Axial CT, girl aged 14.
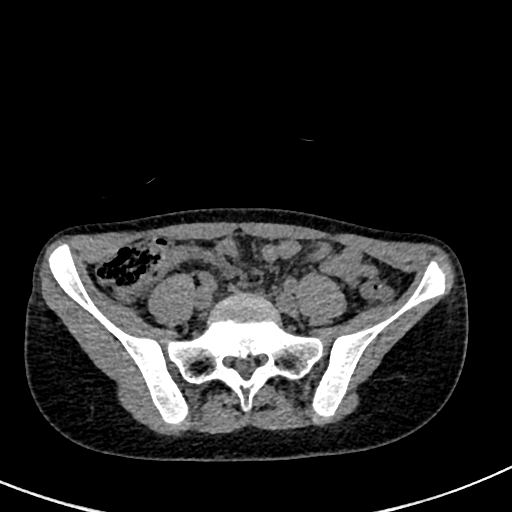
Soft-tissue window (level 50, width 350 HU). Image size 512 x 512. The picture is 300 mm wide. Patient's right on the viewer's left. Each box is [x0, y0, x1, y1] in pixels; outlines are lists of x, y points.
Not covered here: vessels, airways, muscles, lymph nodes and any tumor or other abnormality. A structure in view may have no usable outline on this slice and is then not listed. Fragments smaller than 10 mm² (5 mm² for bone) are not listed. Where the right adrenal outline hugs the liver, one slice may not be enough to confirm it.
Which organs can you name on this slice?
Large intestine and small intestine.
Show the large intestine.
Outline 148,237 164,237 169,240 168,270 142,299 134,302 121,301 98,283 94,274 94,266 116,248; [360, 280, 394, 303].
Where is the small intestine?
Outline 228,236 233,237 237,247 238,256 231,257 225,254 223,255 233,266 242,270 239,275 227,279 213,264 198,259 183,261 172,270 169,270 171,264 172,246 180,244 194,244 205,248 211,248; [262, 239, 303, 263]; outline 317,240 330,244 336,254 341,254 346,246 359,249 363,253 361,262 363,264 375,265 378,268 379,276 377,278 369,278 359,275 358,277 361,280 360,283 351,289 339,277 322,273 317,268 319,264 318,261 309,262 306,259 306,255 312,249 310,244.
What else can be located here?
Bones: outline 63,245 68,247 81,284 98,311 124,333 136,338 153,340 160,347 167,372 187,407 187,412 180,421 170,423 164,419 153,402 138,365 121,341 72,298 55,278 49,258; outline 228,320 237,324 272,321 287,334 319,340 321,355 296,378 281,373 270,375 253,394 251,405 245,408 238,394 225,381 218,377 198,383 188,381 166,353 171,342 190,342 202,336 214,322 with a hole 250,352 265,353 269,358 248,381 222,365 222,358 226,355 244,357; outline 432,262 436,263 444,275 443,292 413,305 381,329 363,349 345,392 333,413 327,416 319,414 313,405 314,397 329,366 334,342 341,336 371,328 395,314 414,294
Skin surface: outline 202,208 296,210 371,228 424,234 448,246 463,272 469,324 463,367 441,409 414,432 381,447 356,453 279,461 135,459 88,449 57,431 37,407 28,387 24,366 25,313 34,265 41,249 56,233 72,226